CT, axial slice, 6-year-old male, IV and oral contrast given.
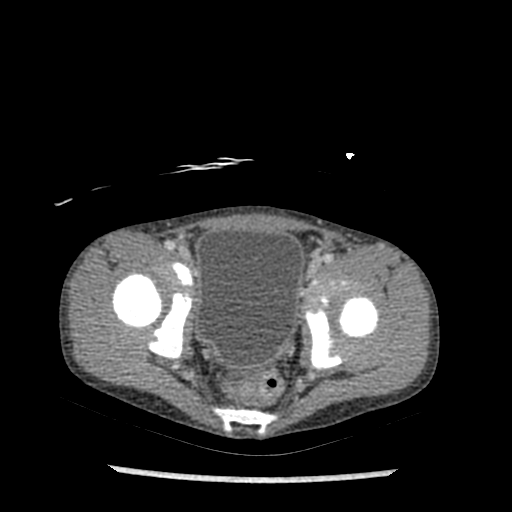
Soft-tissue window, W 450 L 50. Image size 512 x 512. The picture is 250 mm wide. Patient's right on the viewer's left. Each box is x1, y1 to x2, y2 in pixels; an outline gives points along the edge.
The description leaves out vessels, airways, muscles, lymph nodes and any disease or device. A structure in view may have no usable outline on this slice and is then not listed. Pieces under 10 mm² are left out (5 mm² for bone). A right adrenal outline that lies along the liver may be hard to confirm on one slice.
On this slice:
| Organ or tissue | Where |
|---|---|
| Right proximal femur | x1=113 y1=275 x2=160 y2=326; 4.6 cm² |
| Urinary bladder | outline [232, 229, 292, 234, 303, 248, 291, 329, 280, 354, 267, 364, 238, 365, 222, 361, 208, 347, 196, 325, 200, 298, 196, 242, 205, 232]; 30.0 cm² |
| Rectum | x1=218 y1=370 x2=284 y2=406; 4.4 cm² |
| Left proximal femur | x1=341 y1=300 x2=376 y2=335; 2.4 cm² |
| Other bones | outline [176, 293, 180, 293, 185, 298, 191, 298, 191, 306, 185, 317, 183, 325, 181, 345, 182, 350, 177, 357, 167, 357, 152, 351, 149, 348, 149, 344, 158, 340, 154, 334, 154, 331, 161, 326, 162, 322, 171, 311, 173, 295]; x1=172 y1=263 x2=192 y2=284; outline [216, 408, 250, 411, 255, 410, 264, 414, 272, 415, 275, 418, 264, 426, 263, 432, 260, 432, 259, 430, 262, 427, 260, 423, 243, 423, 236, 420, 231, 420, 228, 422, 230, 429, 227, 430, 225, 429, 224, 420, 215, 411]; outline [319, 312, 323, 312, 325, 314, 329, 327, 328, 335, 331, 341, 327, 348, 328, 355, 330, 357, 337, 356, 341, 360, 341, 362, 337, 365, 325, 368, 318, 368, 312, 364, 312, 334, 308, 325, 308, 321, 306, 319, 307, 313, 316, 314]; x1=319 y1=296 x2=327 y2=306 |
| Skin surface | outline [226, 206, 274, 206, 303, 212, 386, 240, 410, 257, 429, 282, 439, 318, 437, 362, 427, 384, 404, 401, 330, 427, 262, 441, 239, 441, 163, 419, 81, 381, 64, 358, 58, 331, 60, 293, 74, 259, 93, 240, 113, 230] |